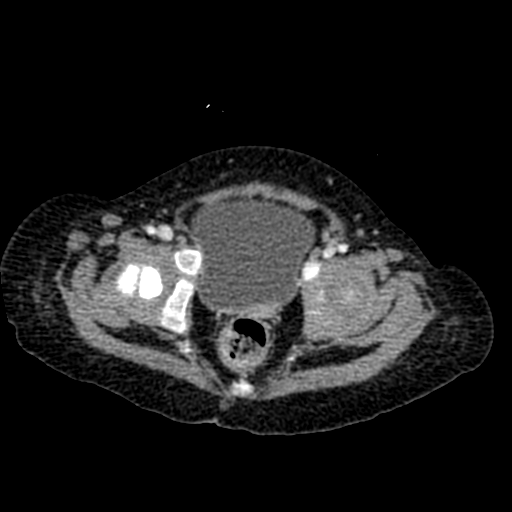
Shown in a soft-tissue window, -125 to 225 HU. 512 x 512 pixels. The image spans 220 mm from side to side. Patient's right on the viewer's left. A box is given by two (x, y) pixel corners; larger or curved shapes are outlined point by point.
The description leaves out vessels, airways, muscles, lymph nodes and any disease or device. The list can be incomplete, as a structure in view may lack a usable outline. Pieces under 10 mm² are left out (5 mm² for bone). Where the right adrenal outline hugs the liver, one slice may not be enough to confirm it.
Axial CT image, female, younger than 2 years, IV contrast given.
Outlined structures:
The right proximal femur is at outline (130, 263) (150, 264) (155, 266) (159, 270) (161, 291) (158, 295) (140, 296) (122, 291) (117, 287) (116, 278) (118, 274) (125, 266). Urinary bladder at outline (238, 202) (263, 202) (309, 219) (314, 228) (314, 241) (299, 266) (295, 292) (289, 299) (230, 313) (214, 309) (198, 297) (203, 257) (192, 237) (191, 224) (193, 217) (203, 210). Rectum: outline (238, 315) (258, 318) (266, 322) (272, 331) (272, 345) (269, 353) (255, 369) (244, 374) (233, 371) (224, 365) (215, 349) (216, 336) (221, 327) (231, 318). Uterus and cervix: (250, 307)-(281, 313). Other bones: outline (182, 279) (191, 284) (192, 287) (191, 293) (187, 298) (184, 309) (183, 321) (185, 327) (181, 331) (178, 331) (162, 323) (162, 319) (164, 317) (163, 311) (167, 301) (174, 292) (177, 283); (175, 248)-(200, 274); (305, 264)-(318, 279). Skin surface: outline (238, 145) (288, 148) (330, 164) (363, 189) (427, 255) (466, 272) (482, 290) (493, 321) (491, 345) (483, 360) (439, 389) (371, 419) (315, 433) (264, 435) (164, 417) (104, 389) (66, 376) (24, 349) (1, 303) (4, 299) (0, 252) (1, 246) (32, 209) (64, 193) (121, 194) (194, 156).